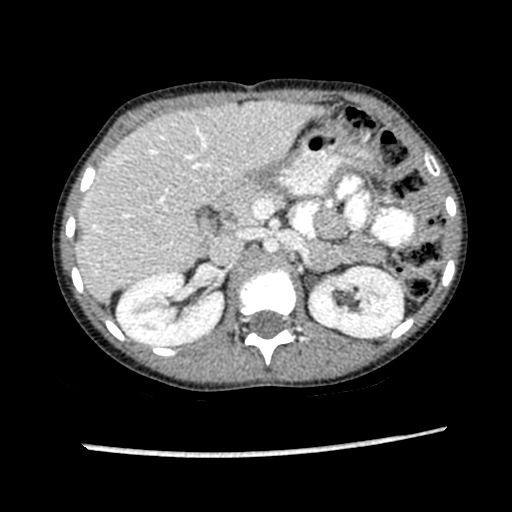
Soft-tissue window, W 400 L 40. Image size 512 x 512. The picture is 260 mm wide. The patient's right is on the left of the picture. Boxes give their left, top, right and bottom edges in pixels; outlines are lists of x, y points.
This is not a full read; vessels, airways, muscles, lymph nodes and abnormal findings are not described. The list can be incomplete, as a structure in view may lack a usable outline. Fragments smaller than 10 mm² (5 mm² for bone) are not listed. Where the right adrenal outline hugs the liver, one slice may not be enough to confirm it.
Transverse CT slice, 10 y, girl, with intravenous and oral contrast.
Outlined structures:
[{"structure": "spinal canal", "location": ["outline (264, 311) (276, 314) (279, 317) (281, 326) (278, 333) (268, 338) (262, 337) (253, 328) (253, 317) (256, 314)"]},
{"structure": "liver", "location": ["outline (247, 101) (297, 102) (315, 106) (318, 113) (305, 122) (283, 155) (241, 176) (198, 210) (195, 215) (198, 248) (190, 267) (146, 275) (121, 288) (106, 302) (96, 300) (86, 289) (80, 273) (77, 221) (82, 201) (110, 151) (140, 125) (166, 112)"]},
{"structure": "stomach", "location": ["outline (317, 128) (340, 130) (370, 147) (375, 153) (379, 169) (375, 173) (347, 169) (324, 195) (288, 197) (272, 183) (271, 174) (296, 148) (301, 138)"]},
{"structure": "pancreas", "location": ["outline (262, 188) (276, 192) (285, 201) (285, 205) (280, 209) (276, 209) (269, 199) (265, 197) (258, 197) (251, 203) (250, 206) (252, 215) (258, 221) (257, 224) (231, 228) (225, 226) (220, 221) (219, 217) (221, 211) (231, 201) (247, 191)"]},
{"structure": "duodenum", "location": ["outline (256, 171) (259, 174) (261, 183) (255, 187) (240, 192) (219, 209) (217, 213) (217, 227) (207, 246) (208, 257) (198, 258) (201, 245) (200, 230) (198, 224) (198, 214) (200, 211) (217, 200) (236, 182)"]},
{"structure": "small intestine", "location": ["outline (349, 171) (366, 176) (390, 205) (414, 214) (415, 231) (406, 244) (385, 247) (379, 260) (341, 263) (316, 271) (306, 256) (304, 238) (289, 222) (288, 208) (302, 200) (326, 196) (339, 178)"]},
{"structure": "large intestine", "location": ["outline (341, 101) (361, 107) (400, 140) (430, 182) (445, 211) (446, 227) (439, 271) (430, 293) (419, 302) (407, 295) (402, 282) (382, 262) (389, 252) (403, 249) (413, 241) (419, 217) (414, 211) (386, 200) (380, 161) (370, 144) (339, 125) (325, 125) (318, 121) (330, 105)"]},
{"structure": "right kidney", "location": ["outline (165, 273) (181, 273) (184, 281) (193, 280) (194, 286) (209, 282) (224, 295) (223, 309) (216, 324) (205, 335) (189, 343) (160, 346) (136, 341) (124, 332) (116, 318) (116, 306) (127, 289) (146, 278)"]},
{"structure": "left kidney", "location": ["outline (358, 265) (378, 268) (394, 277) (401, 286) (403, 318) (379, 337) (359, 338) (348, 335) (336, 328) (322, 325) (308, 311) (310, 292) (319, 282)"]},
{"structure": "bones", "location": ["left=66, top=218, right=75, bottom=236", "left=72, top=269, right=83, bottom=291", "left=81, top=168, right=95, bottom=190", "left=106, top=321, right=123, bottom=339", "left=154, top=347, right=173, bottom=355", "outline (277, 271) (285, 272) (293, 287) (295, 301) (292, 309) (286, 314) (279, 313) (272, 309) (260, 309) (249, 314) (243, 313) (242, 310) (245, 305) (243, 302) (242, 291) (246, 286) (259, 276)", "outline (283, 331) (287, 331) (291, 336) (291, 340) (286, 343) (278, 344) (274, 348) (268, 362) (266, 361) (260, 349) (257, 346) (248, 345) (246, 343) (246, 339) (250, 334) (255, 334) (267, 340) (273, 338)", "left=392, top=320, right=412, bottom=337", "left=425, top=155, right=439, bottom=174", "left=442, top=261, right=453, bottom=284", "left=446, top=197, right=455, bottom=215"]},
{"structure": "skin surface", "location": ["outline (277, 78) (338, 80) (369, 86) (392, 99) (431, 139) (450, 166) (465, 205) (467, 248) (457, 287) (438, 319) (411, 347) (379, 369) (344, 383) (202, 393) (145, 377) (104, 352) (79, 325) (62, 295) (52, 252) (54, 217) (62, 189) (78, 159) (107, 119) (132, 98) (192, 82) (251, 83)"]}]